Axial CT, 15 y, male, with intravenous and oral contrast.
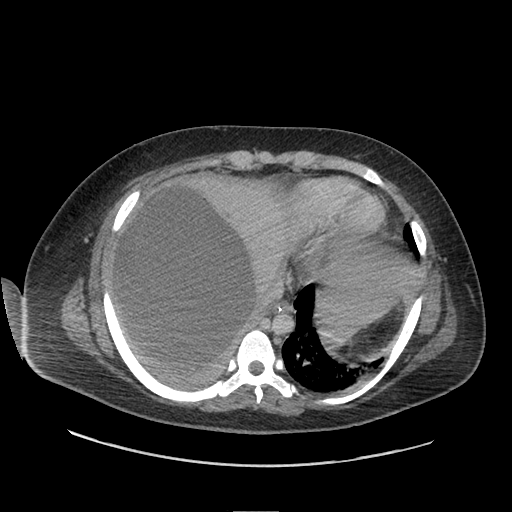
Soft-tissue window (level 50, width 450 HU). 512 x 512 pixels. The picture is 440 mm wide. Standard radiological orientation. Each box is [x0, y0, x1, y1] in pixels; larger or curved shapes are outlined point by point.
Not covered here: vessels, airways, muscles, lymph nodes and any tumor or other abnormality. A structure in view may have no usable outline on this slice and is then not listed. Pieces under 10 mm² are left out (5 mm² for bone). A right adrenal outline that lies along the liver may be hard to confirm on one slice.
Anatomy:
- Liver: outline 196,173 219,174 267,186 281,199 296,232 305,239 381,245 403,254 421,268 419,285 411,303 406,306 401,300 341,344 328,349 322,341 317,319 322,287 314,278 301,278 294,255 290,253 222,373 196,389 162,383 141,363 126,341 110,293 112,258 120,233 139,201 166,180; 278.8 cm²
- Spinal canal: outline 255,360 259,361 263,366 263,369 260,373 253,373 249,370 249,364
- Esophagus: outline 278,300 288,301 292,306 291,310 287,312 273,313 271,310 272,304; 1.8 cm²
- Left lung: outline 308,286 313,289 314,294 312,324 325,352 346,368 357,371 354,381 341,389 331,391 310,389 297,381 284,364 282,346 296,327 294,301 298,293; outline 406,226 408,226 411,230 413,241 415,244 414,250 412,250 409,247 404,239 403,232; 28.3 cm²
- Heart: outline 322,176 345,178 379,198 386,212 382,225 374,232 359,237 319,234 302,227 289,209 288,192 298,180; 35.3 cm²
- Bones: outline 106,293 131,352 139,364 161,384 179,391 196,392 219,381 222,383 227,381 239,368 237,356 243,339 250,332 258,330 267,337 273,351 275,358 272,364 273,372 291,387 293,386 295,391 286,397 272,385 263,383 260,385 262,397 259,402 256,401 256,387 248,383 243,383 225,396 216,394 197,401 173,400 155,393 134,375 114,343 104,311 with a hole 256,359 264,365 264,370 258,376 248,371 249,363; outline 134,192 139,193 138,198 122,224 118,229 115,230 113,228 115,217 121,205; [228, 360, 235, 370]; [276, 360, 282, 369]; outline 419,298 421,298 420,312 411,335 395,361 384,374 370,388 348,401 342,403 326,403 323,401 328,398 339,398 352,394 361,389 381,372 390,357 391,350 402,330 412,306 415,301; outline 369,169 377,175 381,181 380,184 370,181 364,177 364,174; outline 414,221 421,228 426,240 425,250 423,254 418,249 412,231 411,224
- Skin surface: outline 221,125 304,126 354,132 398,150 428,175 449,205 465,238 483,300 485,344 476,369 465,382 439,397 362,425 334,431 256,436 188,429 142,419 53,383 27,364 10,327 1,285 6,281 19,284 24,279 36,244 72,191 104,162 138,142 184,128